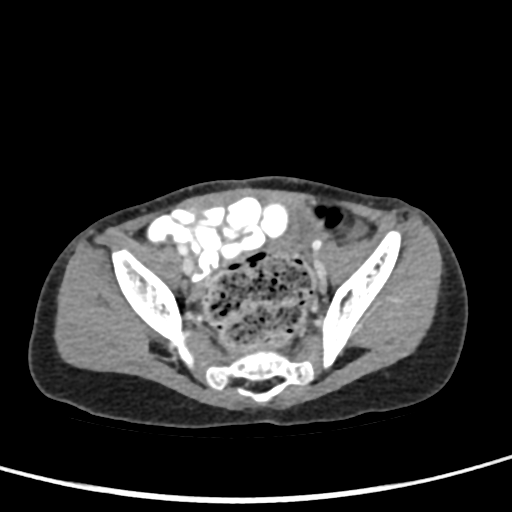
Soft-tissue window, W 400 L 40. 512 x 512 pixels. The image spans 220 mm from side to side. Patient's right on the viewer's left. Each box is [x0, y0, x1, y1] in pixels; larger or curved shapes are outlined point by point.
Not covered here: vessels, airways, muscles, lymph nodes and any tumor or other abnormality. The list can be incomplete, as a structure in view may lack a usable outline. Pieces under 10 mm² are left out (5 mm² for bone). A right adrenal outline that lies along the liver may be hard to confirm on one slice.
Axial CT, 3-year-old boy, contrast given.
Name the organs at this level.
Small intestine, large intestine, urinary bladder and rectum.
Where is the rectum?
Outline 264,303 295,303 301,307 301,323 294,336 283,343 270,346 249,348 224,346 221,337 228,323 240,312.
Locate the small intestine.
Outline 247,195 269,199 286,209 288,226 284,236 232,258 202,281 190,281 195,263 188,243 152,243 146,238 150,223 169,210 214,206.
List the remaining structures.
- Large intestine: outline 263,248 303,256 315,278 316,287 312,299 306,306 292,299 254,303 235,313 220,332 216,331 208,323 202,308 202,299 210,280 229,262; [308, 204, 346, 232]; [348, 220, 369, 240]
- Urinary bladder: outline 296,205 305,210 311,217 316,225 315,232 298,249 288,250 274,247 272,245 273,244 285,240 289,236 292,226 293,208
- Bones: outline 121,250 130,253 173,295 181,319 180,329 184,336 183,343 192,358 191,364 182,358 178,347 169,338 155,330 136,312 124,295 116,277 112,259 113,253; outline 259,352 271,352 297,364 308,362 311,365 312,376 305,382 287,384 279,392 264,401 257,401 250,395 241,394 238,390 241,389 254,395 264,394 284,383 287,380 284,375 275,374 255,379 234,375 220,389 213,387 209,383 206,376 209,368 229,367 242,358; outline 391,231 399,234 400,243 390,274 355,323 333,361 325,366 323,323 335,293
- Skin surface: outline 262,176 302,178 394,198 416,207 436,224 453,250 467,293 467,328 463,346 449,379 436,393 400,409 328,423 176,429 92,415 51,398 39,388 32,376 28,357 36,305 52,265 78,234 109,214 186,186